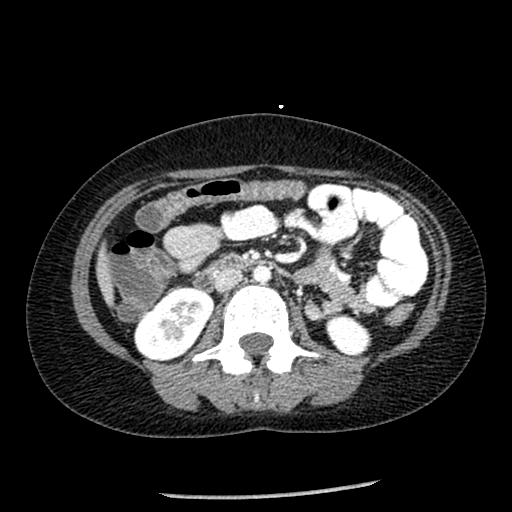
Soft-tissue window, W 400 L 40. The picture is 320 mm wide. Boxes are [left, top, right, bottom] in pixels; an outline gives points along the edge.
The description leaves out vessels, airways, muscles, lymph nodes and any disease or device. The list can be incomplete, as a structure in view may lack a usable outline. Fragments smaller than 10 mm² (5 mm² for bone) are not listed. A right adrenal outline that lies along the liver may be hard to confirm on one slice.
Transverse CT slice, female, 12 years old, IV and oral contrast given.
Anatomy:
| Organ or tissue | Where |
|---|---|
| Liver | outline 103,240 105,258 114,301 112,309 109,308 104,299 95,274 96,256; 2.8 cm² |
| Duodenum | outline 232,253 246,259 270,260 288,271 290,275 287,276 270,265 256,263 251,264 243,270 235,267 224,267 221,269 214,270 212,273 212,278 214,282 212,292 208,292 201,287 192,284 192,280 202,269; 4.3 cm² |
| Small intestine | outline 324,183 350,184 381,192 410,213 417,224 428,259 427,276 416,294 376,312 337,312 309,320 305,314 305,303 308,300 319,306 329,297 313,285 301,285 291,279 296,271 313,264 320,254 320,244 300,229 285,228 249,240 225,240 194,272 186,275 180,273 175,259 162,246 162,235 167,229 191,222 214,227 226,210 260,203 280,218 292,208 303,208 309,192; 69.5 cm² |
| Large intestine | outline 223,177 268,181 302,179 307,183 307,190 299,198 202,203 176,215 155,236 157,247 175,265 175,279 164,287 161,295 138,319 122,322 116,314 119,294 111,280 107,260 111,244 136,229 134,214 148,202 189,184; outline 406,301 412,301 415,303 416,306 410,316 400,326 396,328 392,328 386,325 383,321 384,313 388,309; 35.6 cm² |
| Right kidney | outline 181,287 193,287 207,293 214,301 213,310 198,337 184,353 166,361 148,359 138,351 134,343 136,326 163,296; 16.1 cm² |
| Left kidney | outline 340,315 350,316 368,329 371,337 370,344 368,348 361,354 354,356 345,355 338,351 331,342 326,332 325,324 328,319; 5.6 cm² |
| Bones | outline 247,286 262,286 276,292 285,306 290,339 301,349 318,355 297,355 288,371 274,372 266,363 270,358 269,349 273,345 273,338 269,334 255,331 244,334 238,340 244,351 244,358 251,364 248,372 226,372 216,358 194,361 192,359 197,354 221,342 226,308 234,295 |
| Skin surface | outline 267,112 316,120 371,138 419,168 455,204 477,242 486,288 483,326 467,364 456,379 426,406 394,421 352,431 249,431 201,438 143,437 104,427 75,413 42,380 32,359 26,330 28,285 36,257 52,224 91,176 140,142 204,120 |